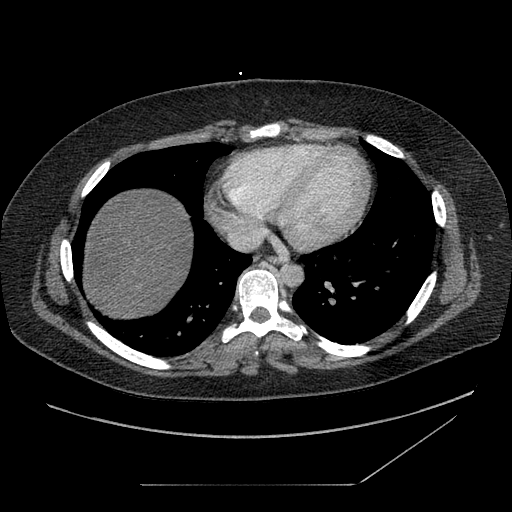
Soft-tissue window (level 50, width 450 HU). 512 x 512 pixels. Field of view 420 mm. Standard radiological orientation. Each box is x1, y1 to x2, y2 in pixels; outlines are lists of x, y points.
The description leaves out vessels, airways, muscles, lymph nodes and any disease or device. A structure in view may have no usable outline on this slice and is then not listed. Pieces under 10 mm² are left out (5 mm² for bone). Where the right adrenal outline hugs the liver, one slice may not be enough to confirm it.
Axial CT image, 16 y, boy, IV and oral contrast given.
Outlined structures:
Vertebral canal: outline [258, 307, 265, 308, 268, 313, 267, 318, 262, 322, 256, 321, 252, 315, 253, 311]
Right lung: outline [205, 142, 219, 142, 230, 151, 217, 157, 205, 174, 203, 219, 221, 241, 233, 250, 249, 255, 251, 262, 236, 278, 233, 297, 225, 313, 201, 342, 177, 355, 152, 355, 114, 336, 99, 318, 127, 321, 153, 316, 163, 310, 182, 287, 192, 266, 195, 239, 192, 217, 184, 204, 157, 187, 132, 187, 109, 197, 96, 211, 85, 232, 79, 281, 74, 275, 72, 242, 84, 200, 114, 166, 140, 152]; area 93.8 cm²
Left lung: outline [363, 143, 403, 161, 416, 176, 431, 200, 435, 235, 427, 275, 401, 316, 384, 331, 365, 341, 339, 343, 314, 330, 297, 313, 292, 297, 306, 278, 301, 257, 342, 242, 359, 228, 372, 207, 378, 190, 378, 173] with a hole [352, 277, 366, 281, 355, 288, 350, 283] with a hole [326, 279, 336, 289, 334, 294, 324, 288] with a hole [329, 297, 335, 298, 334, 306, 327, 301]; area 103.6 cm²
Heart: outline [290, 141, 344, 143, 360, 149, 369, 158, 376, 175, 375, 191, 367, 213, 347, 237, 314, 252, 252, 254, 230, 247, 213, 232, 204, 216, 203, 190, 208, 168, 221, 156, 240, 148]; area 111.4 cm²
Esophagus: x1=273 y1=256 x2=282 y2=263
Liver: outline [137, 189, 158, 190, 181, 203, 191, 227, 191, 260, 182, 283, 158, 310, 133, 318, 117, 318, 101, 311, 86, 295, 83, 279, 86, 242, 100, 210, 115, 196]; area 76.8 cm²
Bone: outline [64, 241, 66, 241, 69, 244, 71, 250, 72, 274, 69, 279, 65, 277, 60, 262, 60, 247]; outline [106, 162, 109, 164, 106, 172, 87, 193, 82, 194, 82, 191, 88, 180, 94, 172]; outline [90, 323, 102, 329, 113, 338, 129, 348, 160, 360, 166, 365, 166, 367, 163, 369, 148, 367, 123, 357, 108, 347, 94, 334, 89, 326]; outline [252, 270, 265, 270, 275, 278, 277, 283, 277, 300, 287, 305, 287, 309, 278, 307, 276, 311, 282, 319, 285, 319, 291, 325, 304, 328, 299, 339, 274, 329, 259, 336, 250, 331, 242, 331, 226, 341, 222, 339, 227, 328, 231, 326, 237, 328, 245, 319, 238, 286, 241, 278] with a hole [257, 306, 267, 309, 271, 316, 261, 324, 253, 322, 248, 317]; outline [273, 124, 276, 124, 279, 127, 278, 132, 274, 135, 258, 135, 253, 137, 250, 134, 253, 130, 257, 130]; outline [323, 339, 344, 346, 364, 346, 367, 350, 361, 355, 348, 357, 339, 356, 329, 353, 320, 346, 320, 343]; outline [369, 136, 374, 136, 385, 140, 394, 146, 402, 155, 399, 157, 383, 151, 367, 139]; outline [432, 274, 435, 275, 435, 282, 431, 292, 415, 317, 409, 321, 408, 310, 410, 305, 427, 278]; outline [435, 192, 440, 195, 445, 207, 445, 221, 443, 224, 440, 224, 436, 220, 434, 215, 432, 195]
Body surface (skin): outline [242, 78, 329, 80, 391, 92, 435, 112, 476, 148, 499, 182, 510, 221, 510, 291, 499, 331, 492, 341, 368, 389, 258, 403, 213, 403, 206, 400, 150, 399, 115, 391, 66, 371, 17, 339, 1, 290, 1, 221, 16, 190, 37, 162, 67, 134, 116, 106, 159, 92]